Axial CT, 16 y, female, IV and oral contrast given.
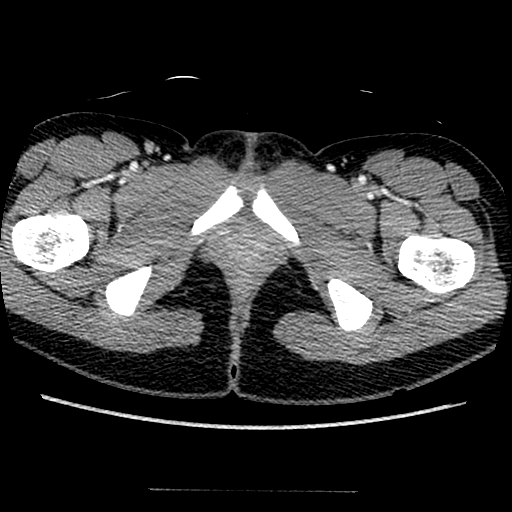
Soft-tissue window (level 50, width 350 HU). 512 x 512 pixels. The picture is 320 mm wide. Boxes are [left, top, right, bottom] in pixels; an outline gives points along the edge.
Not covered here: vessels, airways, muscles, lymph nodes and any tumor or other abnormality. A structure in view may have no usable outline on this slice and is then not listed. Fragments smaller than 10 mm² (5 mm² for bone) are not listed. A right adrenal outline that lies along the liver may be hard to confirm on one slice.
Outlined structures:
Rectum: outline 237,270 248,271 253,277 253,286 246,301 242,305 237,305 234,301 230,284 230,277
Upper right femur: outline 66,215 76,216 86,225 88,246 80,258 54,270 39,269 18,258 14,251 12,237 17,223 34,216 53,219
Upper left femur: outline 410,236 431,240 455,239 468,244 473,251 474,258 470,277 458,287 437,292 405,276 399,270 398,261 401,246
Remaining bones: [47, 214, 51, 218]; outline 142,267 149,267 151,269 149,277 133,312 129,315 122,315 115,312 107,302 105,294 106,287 114,280 134,272; outline 230,186 233,186 237,191 236,194 240,198 242,205 236,212 225,220 214,224 211,227 197,234 194,234 192,232 194,222 200,216 203,215; outline 261,189 265,191 276,207 293,226 298,238 297,243 285,238 269,224 257,216 254,212 253,203 257,197 258,191; outline 332,279 339,279 345,282 371,302 371,313 361,327 355,330 345,330 339,324 336,310 328,290 328,284
Body surface (skin): outline 77,111 148,120 188,138 198,138 218,130 276,132 311,148 322,148 360,136 424,132 457,142 494,175 510,214 510,298 494,345 479,359 424,385 378,399 336,405 284,405 232,395 210,399 149,395 96,381 35,353 16,339 1,298 1,213 16,166 33,131 48,118